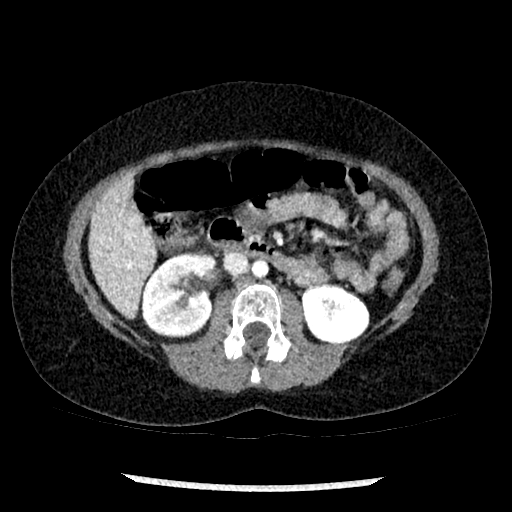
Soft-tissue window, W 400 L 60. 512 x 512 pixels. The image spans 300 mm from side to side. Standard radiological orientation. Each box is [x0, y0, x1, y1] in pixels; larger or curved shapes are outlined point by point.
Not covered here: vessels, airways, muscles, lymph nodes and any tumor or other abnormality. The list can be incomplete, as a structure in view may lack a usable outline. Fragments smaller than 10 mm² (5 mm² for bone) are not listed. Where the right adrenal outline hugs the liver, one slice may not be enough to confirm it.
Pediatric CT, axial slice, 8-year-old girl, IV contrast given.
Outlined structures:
The liver is at outline 130,174 133,203 157,252 132,319 118,311 103,294 92,270 88,251 90,223 97,203 115,183. Large bowel at outline 258,146 282,146 299,152 305,158 301,178 281,191 263,193 231,207 199,214 193,220 193,225 201,230 199,246 164,255 134,200 132,188 138,175 156,164 196,156 227,160 245,148; [381, 264, 405, 297]. The right kidney is at outline 188,252 210,254 216,259 213,276 209,280 188,273 179,282 188,295 203,288 211,303 211,312 206,323 198,331 181,337 164,336 151,329 144,321 143,290 151,275 164,261. The duodenum is at outline 223,215 229,215 236,218 252,236 276,248 279,251 279,256 274,260 268,260 257,256 249,257 241,251 223,249 209,242 206,234 210,222 214,218. Small bowel: outline 316,156 356,164 367,173 375,191 390,198 391,204 406,215 408,253 377,276 378,285 367,296 361,295 344,280 298,286 271,264 281,254 293,257 308,255 324,266 335,258 349,255 364,266 380,245 369,233 366,214 347,191 336,193 350,212 344,231 302,216 279,222 264,232 252,232 232,212 233,208 252,198 295,186 303,178 307,161. The left kidney is at outline 321,283 336,284 357,296 364,303 370,320 367,328 359,337 345,343 330,343 318,339 310,331 303,313 302,297 308,288. The bone is at outline 255,284 269,286 274,289 280,301 280,325 283,335 290,343 287,353 281,361 266,359 269,347 267,340 271,335 271,330 267,324 259,320 251,321 244,326 242,330 244,344 240,356 229,358 224,351 224,341 233,323 233,301 242,290; [251, 368, 260, 382]. The body surface (skin) is at outline 235,80 302,84 367,102 390,115 426,144 463,186 487,241 491,307 487,328 476,354 461,374 444,388 405,407 353,419 314,421 256,409 204,425 154,427 88,411 59,394 36,371 16,327 10,268 18,225 43,179 86,137 117,116 168,94.